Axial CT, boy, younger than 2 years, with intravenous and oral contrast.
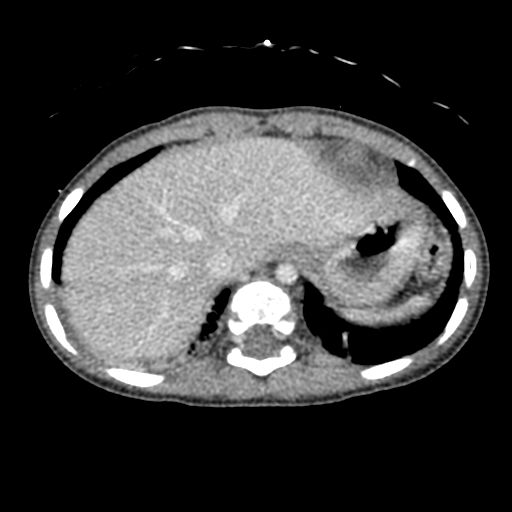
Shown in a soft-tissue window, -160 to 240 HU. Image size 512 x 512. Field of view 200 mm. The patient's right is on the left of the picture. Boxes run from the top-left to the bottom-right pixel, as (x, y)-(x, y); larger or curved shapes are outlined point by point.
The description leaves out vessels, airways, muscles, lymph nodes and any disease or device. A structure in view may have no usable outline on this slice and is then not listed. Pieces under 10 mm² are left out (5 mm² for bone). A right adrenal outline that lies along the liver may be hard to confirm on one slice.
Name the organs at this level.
Right lung, liver, spinal canal, esophagus, left lung, stomach, heart, spleen and large intestine.
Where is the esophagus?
At (274, 245)-(301, 262).
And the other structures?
- Right lung: outline (154, 149) (156, 152) (152, 156) (101, 192) (77, 219) (71, 228) (61, 251) (59, 273) (56, 278) (53, 274) (54, 249) (60, 228) (67, 216) (91, 187) (109, 170); (216, 291)-(227, 308)
- Liver: outline (230, 136) (293, 139) (318, 164) (346, 184) (358, 188) (394, 186) (414, 208) (385, 212) (329, 245) (282, 244) (266, 261) (226, 279) (216, 288) (194, 336) (174, 354) (138, 361) (112, 361) (91, 354) (78, 340) (68, 319) (60, 284) (64, 252) (80, 219) (105, 192) (164, 150) (179, 144); outline (423, 223) (426, 224) (426, 227) (416, 262) (408, 278) (396, 292) (380, 299) (361, 303) (341, 299) (342, 297) (352, 299) (359, 298) (377, 288) (386, 278) (394, 262) (408, 248) (419, 226)
- Spinal canal: (241, 325)-(280, 358)
- Left lung: outline (455, 236) (463, 255) (463, 269) (456, 288) (455, 303) (442, 329) (425, 345) (385, 361) (361, 363) (354, 359) (350, 329) (344, 329) (340, 333) (340, 341) (336, 347) (326, 346) (322, 338) (310, 329) (304, 316) (308, 285) (318, 292) (321, 304) (350, 328) (382, 333) (398, 330) (419, 320) (436, 305) (448, 285) (454, 261); outline (398, 165) (402, 165) (415, 170) (427, 182) (444, 204) (454, 220) (456, 226) (454, 230) (450, 230) (427, 203) (410, 193) (402, 186) (398, 175)
- Stomach: outline (390, 212) (406, 213) (413, 220) (415, 227) (407, 245) (392, 261) (378, 285) (357, 296) (345, 295) (330, 287) (324, 278) (322, 255)
- Heart: (335, 142)-(389, 176)
- Spleen: outline (413, 296) (430, 298) (432, 301) (425, 307) (410, 315) (386, 323) (361, 323) (344, 317) (336, 310) (337, 307) (358, 310) (389, 309) (403, 305)
- Large intestine: (414, 221)-(450, 283)
- Skeleton: (40, 249)-(51, 287); outline (47, 305) (53, 307) (63, 329) (65, 339) (73, 348) (75, 353) (73, 353) (63, 346) (52, 332) (47, 322) (45, 314) (45, 307); (59, 188)-(82, 219); (107, 368)-(162, 386); outline (286, 346) (291, 348) (295, 357) (289, 363) (277, 367) (263, 375) (254, 373) (244, 367) (233, 365) (227, 360) (228, 355) (235, 348) (237, 348) (245, 357) (262, 360) (270, 357) (279, 357) (281, 354) (281, 350); (228, 281)-(293, 335); (362, 358)-(410, 379); outline (464, 298) (467, 302) (465, 313) (452, 333) (440, 343) (440, 339) (446, 331) (446, 326) (452, 316) (458, 301); (443, 191)-(465, 227); (464, 250)-(476, 285)
- Outer skin contour: outline (296, 105) (341, 110) (395, 130) (418, 146) (464, 198) (485, 241) (488, 284) (479, 318) (462, 346) (434, 371) (405, 385) (332, 403) (291, 407) (203, 407) (135, 399) (102, 389) (68, 368) (49, 347) (34, 318) (29, 270) (40, 228) (70, 182) (112, 142) (168, 116) (207, 106) (265, 108)